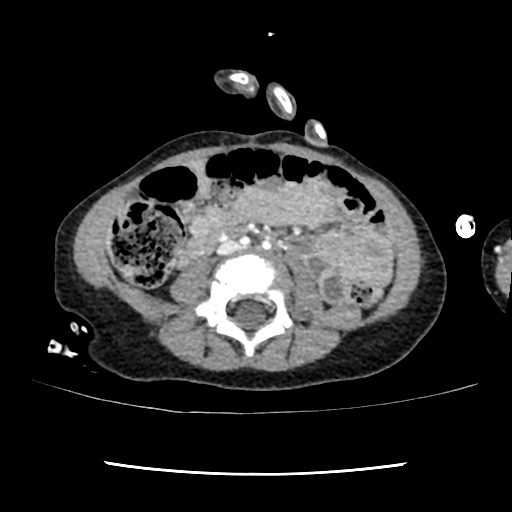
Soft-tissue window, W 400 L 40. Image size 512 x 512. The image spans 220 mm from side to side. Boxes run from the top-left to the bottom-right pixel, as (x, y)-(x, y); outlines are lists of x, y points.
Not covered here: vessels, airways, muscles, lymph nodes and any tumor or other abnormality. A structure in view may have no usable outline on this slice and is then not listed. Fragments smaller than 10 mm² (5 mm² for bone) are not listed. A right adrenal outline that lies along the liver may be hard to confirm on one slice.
CT, axial slice, boy under 2 years old, IV contrast given.
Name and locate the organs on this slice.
| Organ or tissue | Where |
|---|---|
| Large intestine | outline (127, 199) (165, 204) (178, 214) (185, 227) (185, 242) (171, 272) (162, 284) (151, 289) (128, 283) (115, 270) (108, 256) (108, 225) (117, 208); outline (240, 147) (268, 148) (275, 151) (280, 157) (278, 174) (257, 181) (251, 185) (234, 177) (216, 179) (208, 177) (205, 174) (205, 163) (209, 158) (216, 154); outline (359, 277) (372, 282) (384, 290) (384, 294) (380, 300) (369, 308) (364, 308) (355, 303) (347, 301) (345, 298) (346, 291) (350, 281) |
| Small intestine | outline (282, 153) (338, 164) (372, 192) (387, 218) (394, 245) (394, 267) (387, 285) (355, 276) (349, 280) (340, 304) (325, 301) (304, 264) (287, 254) (286, 236) (303, 234) (307, 228) (302, 225) (271, 226) (250, 222) (239, 237) (224, 233) (217, 239) (210, 255) (180, 269) (176, 264) (188, 238) (182, 216) (167, 203) (128, 195) (133, 185) (150, 171) (197, 158) (205, 159) (203, 173) (208, 179) (232, 178) (250, 187) (280, 174) |
| Bones | outline (244, 255) (254, 256) (272, 269) (273, 278) (269, 288) (282, 295) (283, 305) (290, 320) (290, 324) (281, 333) (258, 342) (250, 354) (238, 339) (221, 333) (197, 312) (197, 308) (209, 299) (212, 285) (217, 278) (216, 274) (221, 266) (233, 258) with a hole (253, 292) (267, 292) (275, 302) (277, 312) (274, 319) (249, 340) (226, 317) (225, 307) (227, 302) (236, 295); (236, 75)-(245, 82); (276, 90)-(288, 105) |
| Skin surface | outline (231, 71) (241, 72) (263, 86) (273, 86) (285, 92) (300, 120) (318, 126) (338, 148) (400, 190) (433, 233) (445, 268) (443, 303) (437, 318) (421, 340) (386, 369) (357, 379) (283, 391) (242, 391) (184, 381) (136, 381) (113, 374) (94, 360) (90, 350) (92, 328) (60, 302) (54, 283) (56, 236) (70, 211) (87, 196) (182, 136) (196, 132) (250, 136) (268, 130) (275, 123) (275, 115) (263, 98) (233, 93) (221, 85) (221, 76); (482, 226)-(510, 297) |